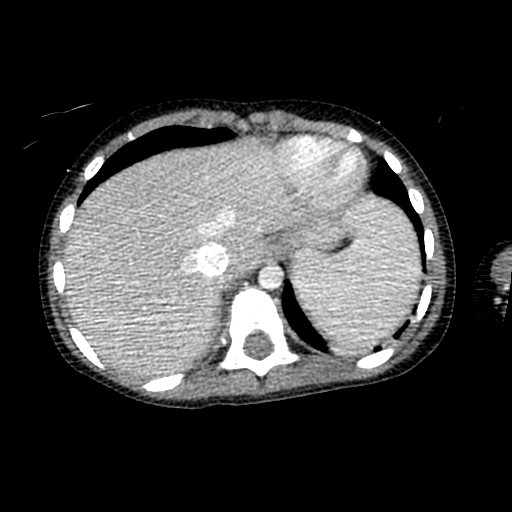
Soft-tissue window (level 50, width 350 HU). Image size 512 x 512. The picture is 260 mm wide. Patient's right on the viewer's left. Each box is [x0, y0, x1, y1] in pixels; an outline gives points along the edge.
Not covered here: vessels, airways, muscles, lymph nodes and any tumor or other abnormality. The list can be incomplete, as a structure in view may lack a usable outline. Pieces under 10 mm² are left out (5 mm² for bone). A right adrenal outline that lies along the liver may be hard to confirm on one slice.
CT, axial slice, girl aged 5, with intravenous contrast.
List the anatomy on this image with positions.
Liver: outline 239,138 253,138 266,144 280,174 295,193 312,206 337,217 343,231 342,241 336,247 295,244 284,251 262,255 245,271 229,279 223,287 209,345 204,354 188,367 161,376 135,376 115,369 91,344 68,300 65,251 80,208 108,180 137,163 162,154
Right lung: outline 171,126 183,126 200,130 222,129 230,133 223,139 207,143 171,145 129,163 108,175 87,192 85,190 87,184 121,148 155,130
Spinal canal: [245, 332, 270, 358]
Esophagus: [258, 255, 276, 266]
Heart: outline 298,134 314,134 346,142 361,150 366,160 366,178 363,187 353,198 339,205 321,206 306,199 296,189 281,166 279,145 283,138
Left lung: outline 288,287 291,290 297,306 311,328 311,330 305,335 300,334 292,326 284,312 283,296 284,291; outline 381,161 383,161 389,167 391,171 399,179 405,189 409,203 419,220 420,228 418,230 410,216 400,204 390,197 378,193 374,190 374,175
Spleen: outline 369,193 392,201 409,218 419,245 420,281 409,315 391,335 376,345 347,350 327,341 308,318 293,290 289,267 293,255 304,246 332,240 338,234 337,223 342,216 354,202
Bones: [53, 262, 64, 291]; [59, 205, 74, 231]; outline 72,328 75,328 85,338 102,365 101,367 96,365 84,355 76,345 72,338; [84, 157, 102, 178]; [144, 374, 180, 391]; outline 251,288 262,291 273,302 281,320 287,351 296,356 293,361 274,365 261,375 246,367 230,369 222,365 232,344 229,329 233,302 237,295 with a hole 256,328 266,332 275,344 275,351 260,361 246,356 242,349 245,336; [347, 129, 360, 141]; outline 385,349 390,349 391,354 384,362 379,365 371,368 364,368 358,365 358,363 363,358; [384, 152, 401, 172]; [409, 189, 424, 212]; [417, 285, 431, 319]; [424, 229, 434, 258]
Skin surface: outline 182,98 239,102 301,98 329,102 378,122 409,151 429,180 445,214 459,279 449,324 437,346 422,361 396,377 359,387 252,405 222,404 176,409 127,397 83,375 62,356 46,324 38,283 40,238 54,195 82,151 107,126 139,108; [470, 240, 510, 326]